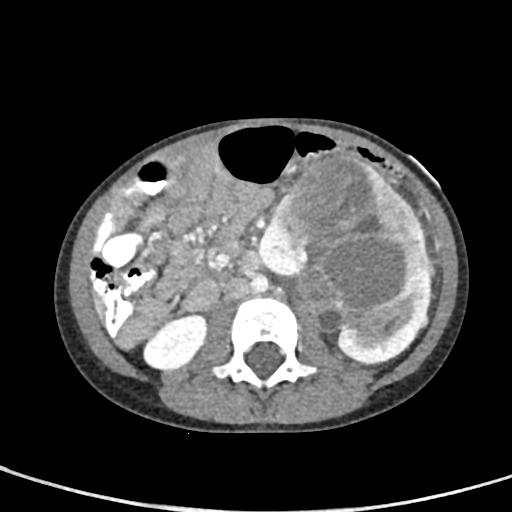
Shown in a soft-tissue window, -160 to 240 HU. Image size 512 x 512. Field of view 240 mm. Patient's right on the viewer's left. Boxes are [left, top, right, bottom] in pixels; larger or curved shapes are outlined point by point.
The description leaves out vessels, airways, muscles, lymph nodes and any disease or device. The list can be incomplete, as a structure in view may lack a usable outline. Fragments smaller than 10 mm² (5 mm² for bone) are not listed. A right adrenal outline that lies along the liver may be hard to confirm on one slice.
CT, axial slice, 3 y, female, with contrast.
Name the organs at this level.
Large intestine, liver, small intestine, right kidney and left kidney.
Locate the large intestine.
Outline 92,252 101,254 111,266 117,269 126,264 151,262 158,266 162,272 161,277 154,284 138,291 133,296 133,312 122,323 114,338 110,337 106,331 107,316 102,297 90,284 88,260; [122, 159, 168, 200]; outline 265,124 316,132 364,146 400,168 403,179 393,185 367,162 346,152 301,160 292,155 279,177 267,184 234,178 218,157 218,140 240,128.
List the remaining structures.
Liver: [91, 289, 105, 320]
Small intestine: outline 212,135 217,136 215,153 225,172 242,184 272,188 275,199 247,225 239,240 243,250 237,258 220,253 218,247 210,245 218,229 215,224 208,227 199,224 182,235 181,241 192,246 193,265 206,266 218,273 228,272 229,278 218,287 219,302 211,309 191,312 179,305 186,298 183,293 169,295 167,303 173,317 132,349 124,351 114,340 124,322 134,314 134,297 155,286 163,277 162,267 147,260 146,256 156,248 154,243 161,241 164,234 160,229 152,229 140,253 116,267 101,252 91,248 104,215 118,193 140,202 147,202 161,193 168,183 170,170 160,155
Right kidney: outline 191,314 203,316 207,323 205,339 192,359 185,365 173,369 156,369 149,366 143,356 144,346 149,339 164,324
Left kidney: outline 343,154 364,162 404,199 421,225 429,261 431,295 423,321 405,350 378,364 358,361 343,353 338,346 343,323 341,315 335,310 321,313 305,307 298,297 298,280 272,271 258,252 262,235 288,190 316,163
Skeleton: outline 256,298 276,300 290,310 297,326 295,359 302,366 314,368 313,372 299,375 294,381 283,379 268,386 265,383 287,356 274,341 259,340 242,353 244,363 261,382 259,386 246,380 234,381 229,373 223,377 215,373 215,368 228,364 234,355 232,326 238,308 244,302
Outer skin contour: outline 249,119 325,120 366,130 414,158 437,181 453,209 463,235 469,268 467,304 459,332 437,372 408,399 382,413 341,427 299,433 208,433 182,429 133,413 105,397 78,370 64,344 54,308 56,264 68,227 92,191 119,166 169,136 204,124